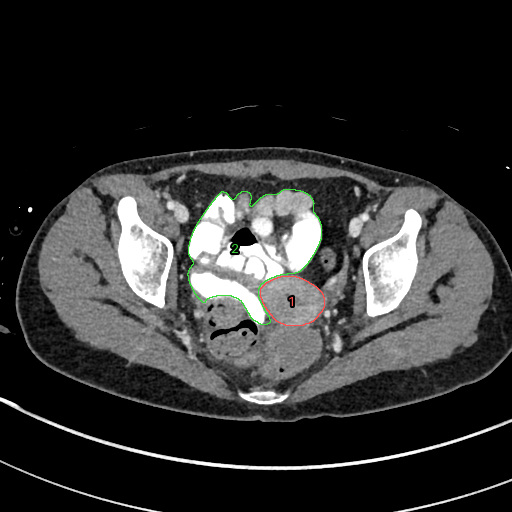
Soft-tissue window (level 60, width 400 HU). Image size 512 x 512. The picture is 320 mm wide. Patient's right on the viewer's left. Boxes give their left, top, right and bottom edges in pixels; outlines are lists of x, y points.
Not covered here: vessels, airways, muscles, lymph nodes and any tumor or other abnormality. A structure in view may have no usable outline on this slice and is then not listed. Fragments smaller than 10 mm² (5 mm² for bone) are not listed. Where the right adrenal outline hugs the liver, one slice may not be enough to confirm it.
Axial CT, 16 y, girl, with contrast.
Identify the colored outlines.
1: uterus and cervix
2: small intestine
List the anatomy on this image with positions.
Small intestine: outline (283, 189) (300, 190) (310, 195) (313, 211) (321, 224) (321, 239) (300, 271) (277, 275) (260, 285) (258, 296) (270, 322) (260, 324) (253, 320) (241, 301) (230, 295) (217, 295) (202, 302) (194, 293) (187, 273) (193, 263) (188, 254) (190, 237) (205, 210) (221, 191) (232, 199) (241, 191) (247, 191) (251, 195) (251, 206) (263, 195) (276, 194)
Large intestine: outline (215, 297) (229, 297) (238, 300) (248, 316) (263, 330) (262, 360) (257, 367) (241, 368) (228, 365) (216, 359) (209, 352) (204, 340) (202, 320) (207, 301); left=320, top=247, right=336, bottom=272
Rectum: outline (278, 326) (316, 330) (321, 337) (322, 343) (317, 359) (310, 366) (299, 373) (280, 380) (267, 377) (260, 370) (264, 360) (263, 345) (266, 335)
Uterus and cervix: outline (280, 276) (302, 278) (322, 292) (324, 307) (313, 321) (303, 325) (285, 325) (276, 321) (266, 309) (260, 297) (260, 288) (266, 282)
Gonad (ovary): left=324, top=272, right=347, bottom=301
Skeleton: outline (126, 196) (135, 200) (140, 219) (152, 230) (165, 237) (173, 248) (162, 307) (140, 297) (130, 287) (122, 271) (118, 255) (122, 228) (117, 208) (120, 200); left=241, top=391, right=286, bottom=403; outline (409, 209) (416, 211) (421, 218) (415, 241) (417, 264) (414, 276) (409, 289) (393, 309) (370, 316) (366, 310) (363, 256) (371, 247) (391, 238) (400, 230) (405, 213)
Outer skin contour: outline (254, 146) (306, 148) (411, 174) (434, 184) (466, 208) (491, 233) (510, 261) (510, 357) (470, 385) (412, 405) (354, 417) (327, 416) (289, 423) (267, 423) (211, 419) (123, 399) (61, 375) (32, 352) (18, 325) (16, 285) (36, 231) (62, 200) (95, 172) (125, 160) (188, 150) (247, 149)